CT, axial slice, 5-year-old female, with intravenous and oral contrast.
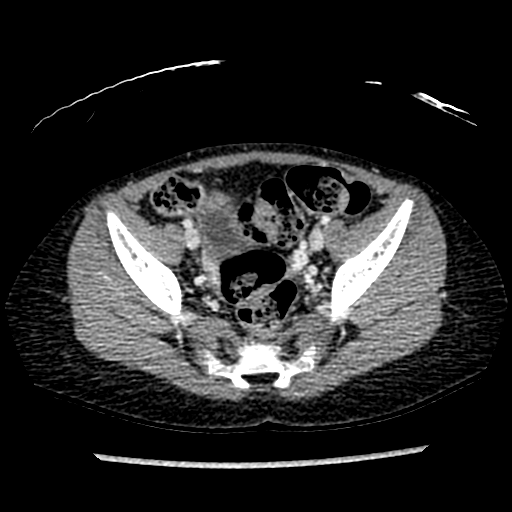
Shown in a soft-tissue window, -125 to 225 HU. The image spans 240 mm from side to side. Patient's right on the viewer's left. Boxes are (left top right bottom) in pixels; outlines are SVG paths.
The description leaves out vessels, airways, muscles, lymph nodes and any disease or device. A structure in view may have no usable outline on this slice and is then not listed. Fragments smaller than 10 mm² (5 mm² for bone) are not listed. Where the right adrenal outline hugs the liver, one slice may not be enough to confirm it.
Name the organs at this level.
Large intestine and urinary bladder.
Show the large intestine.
Outline M170 174L201 184L209 199L199 209L174 219L154 210L150 205L151 194L159 182Z; outline M301 162L342 170L368 185L371 194L359 216L315 217L300 241L279 250L297 287L295 304L286 324L277 333L253 336L242 327L232 307L220 296V268L248 247L239 220V204L270 177Z.
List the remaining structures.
- Urinary bladder: outline M215 204H220L231 212L237 220L243 234V242L239 249L232 255L225 257L211 254L202 244L198 234V220L200 216Z
- Bones: outline M109 213L115 214L137 242L175 276L181 294L179 313L171 314L158 307L127 272L110 235L107 224Z; outline M259 344L261 346L277 347L278 350L274 356L280 362H290L302 356L304 357L306 355L304 352L313 346L315 352L309 355L313 360V367L306 371L294 373L289 378L288 384L284 387H278L274 384L279 377V373L276 371L242 373L240 377L248 384L246 388L237 387L229 377L209 372L207 362L216 360L226 367L236 365L243 357L240 350L251 346L255 347Z; outline M406 199L412 202L411 211L391 259L354 302L342 311H334L331 307V294L336 272L346 260L358 255L385 229Z
- Skin surface: outline M244 142L297 143L342 152L410 174L438 191L481 238L507 293L497 338L484 366L462 383L407 409L374 419L325 427L260 425L196 429L163 425L95 407L52 392L37 383L16 343L8 318L7 298L22 266L57 220L80 197L111 179L190 150Z